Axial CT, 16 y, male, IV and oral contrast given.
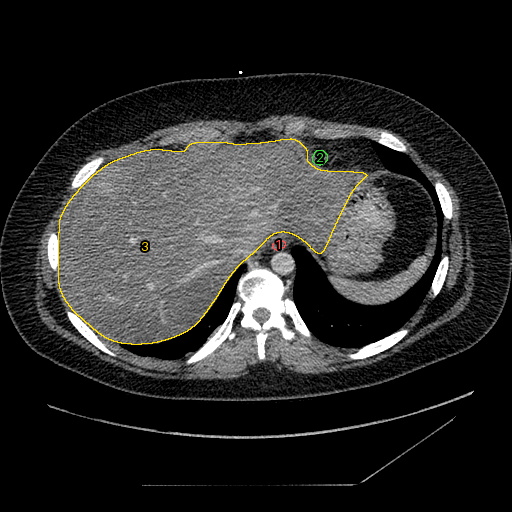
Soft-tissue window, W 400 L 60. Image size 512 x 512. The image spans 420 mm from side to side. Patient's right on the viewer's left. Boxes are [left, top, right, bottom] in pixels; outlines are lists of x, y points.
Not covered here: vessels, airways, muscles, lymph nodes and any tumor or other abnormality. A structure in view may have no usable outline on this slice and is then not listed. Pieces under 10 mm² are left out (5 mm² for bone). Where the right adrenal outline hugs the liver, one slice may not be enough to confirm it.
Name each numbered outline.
1: esophagus
2: heart
3: liver
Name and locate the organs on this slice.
Liver: outline 290,138 306,148 307,160 318,169 367,175 350,194 321,253 291,233 274,233 235,269 194,326 157,342 131,344 113,341 98,333 71,309 58,283 59,219 72,196 98,170 114,160 144,150 183,151 195,142 245,144; 267.6 cm²
Right lung: outline 238,271 240,273 235,286 235,293 226,317 196,349 187,351 175,359 162,359 153,355 139,355 130,349 131,346 146,346 166,342 190,330 206,315 226,284; 14.6 cm²
Spinal canal: [254, 308, 268, 321]
Esophagus: [272, 240, 285, 250]
Left lung: outline 298,246 309,253 337,294 360,306 383,306 397,300 422,278 437,254 439,260 421,302 401,326 375,341 344,347 317,337 308,328 296,306 296,259 292,250; outline 375,143 404,154 416,166 433,187 434,196 432,196 424,185 414,177 389,169 383,163 376,152 373,145; 48.4 cm²
Heart: [312, 150, 327, 165]; 1.4 cm²
Stomach: outline 367,185 376,187 391,206 394,213 393,230 381,245 382,258 372,273 357,276 342,275 328,266 326,252 340,229 355,193 359,188; 28.1 cm²
Spleen: outline 424,253 427,253 430,260 422,274 400,295 383,303 366,305 351,301 338,293 328,278 328,274 332,273 346,280 357,282 380,280 396,274; 14.8 cm²
Bones: [48, 234, 57, 267]; outline 69,313 72,313 77,316 110,352 108,353 100,349 87,339 72,323 68,316; outline 98,159 100,159 101,161 95,170 80,185 75,187 72,183 79,171 90,162; outline 235,304 239,304 240,307 231,322 230,332 233,336 231,338 227,337 206,356 191,362 189,360 204,346 222,326 232,307; outline 256,269 267,270 281,281 283,285 281,299 283,301 289,300 293,303 307,328 307,335 296,328 292,317 286,312 282,312 280,315 283,319 283,328 293,334 290,339 284,337 279,327 272,326 267,329 262,328 258,330 242,325 242,319 244,317 242,308 245,300 241,294 249,297 253,293 252,289 263,281 260,277 246,277 251,271 with a hole 258,307 265,307 270,311 270,317 263,325 260,325 252,317 253,310; [256, 333, 266, 358]; outline 401,331 404,331 405,334 398,341 386,349 363,358 352,357 353,354 356,354 366,346; outline 383,133 390,134 396,138 402,144 404,149 395,149 382,143 380,139; outline 445,258 447,259 447,270 440,289 438,292 435,293 432,283 440,263; [436, 184, 451, 217]
Skin surface: outline 284,72 334,74 400,92 441,117 480,156 503,199 510,221 511,239 510,290 499,317 489,331 464,352 382,385 326,397 269,403 207,403 138,397 63,369 33,350 14,326 2,296 1,229 26,179 61,134 94,108 157,84